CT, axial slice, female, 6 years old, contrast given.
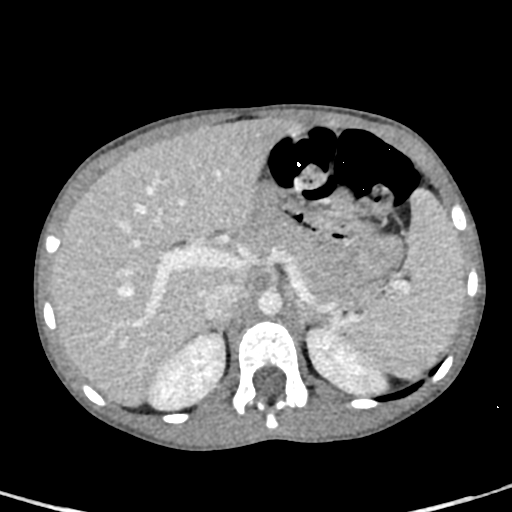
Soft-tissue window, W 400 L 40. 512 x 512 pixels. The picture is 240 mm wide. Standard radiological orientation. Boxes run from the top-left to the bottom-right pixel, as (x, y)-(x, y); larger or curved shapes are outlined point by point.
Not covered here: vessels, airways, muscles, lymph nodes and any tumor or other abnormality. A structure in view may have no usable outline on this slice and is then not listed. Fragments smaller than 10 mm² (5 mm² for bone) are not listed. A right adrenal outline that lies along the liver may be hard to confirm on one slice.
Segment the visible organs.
Liver at outline (272, 117) (296, 118) (304, 126) (299, 132) (281, 134) (269, 146) (257, 173) (245, 222) (234, 228) (179, 241) (167, 252) (167, 262) (173, 271) (193, 266) (225, 266) (245, 269) (247, 275) (238, 281) (219, 285) (211, 292) (200, 326) (151, 373) (144, 403) (133, 408) (117, 405) (83, 375) (68, 354) (54, 310) (51, 277) (73, 205) (97, 178) (145, 146) (207, 126). Right kidney at outline (208, 333) (217, 334) (224, 342) (224, 369) (219, 380) (203, 397) (187, 407) (176, 410) (160, 410) (153, 407) (148, 396) (154, 373) (187, 342). Right adrenal gland at (197, 319)-(225, 336). The stomach is at outline (262, 181) (275, 185) (294, 201) (318, 213) (346, 221) (367, 219) (381, 233) (400, 236) (404, 246) (401, 265) (395, 271) (373, 279) (347, 277) (331, 266) (294, 227) (280, 220) (259, 223) (253, 231) (252, 242) (245, 240) (236, 231) (248, 222). The spinal canal is at outline (263, 365) (276, 366) (283, 371) (285, 375) (285, 382) (282, 390) (279, 393) (272, 395) (264, 395) (258, 392) (254, 387) (254, 372). The pancreas is at outline (272, 222) (284, 224) (292, 229) (323, 262) (347, 280) (371, 283) (383, 278) (399, 293) (400, 298) (389, 307) (367, 313) (343, 311) (323, 305) (313, 295) (288, 250) (271, 249) (267, 255) (259, 250) (256, 230) (261, 225). Large intestine at outline (312, 124) (370, 130) (419, 166) (423, 177) (421, 184) (403, 205) (382, 218) (336, 217) (299, 201) (270, 179) (264, 170) (264, 161) (273, 143) (281, 136) (300, 134). The left adrenal gland is at outline (296, 298) (310, 310) (326, 317) (327, 319) (326, 321) (320, 323) (307, 322) (305, 324) (303, 334) (299, 340) (298, 338) (300, 325) (294, 306) (294, 300). Left kidney at outline (318, 327) (335, 332) (346, 339) (383, 374) (389, 384) (389, 389) (370, 395) (352, 395) (325, 378) (312, 364) (306, 343) (307, 332). Spleen: outline (419, 188) (426, 189) (438, 200) (455, 228) (464, 263) (465, 294) (459, 326) (444, 353) (424, 372) (401, 378) (375, 364) (345, 332) (405, 300) (412, 293) (405, 256) (412, 218) (410, 199). The left lung is at (386, 385)-(415, 398). The bones are at (44, 303)-(55, 328); (46, 236)-(59, 252); (83, 386)-(104, 405); (164, 414)-(187, 423); outline (266, 321) (283, 326) (292, 339) (296, 352) (297, 369) (307, 394) (306, 400) (302, 406) (285, 404) (278, 408) (277, 404) (280, 401) (286, 401) (287, 377) (275, 363) (268, 363) (253, 372) (251, 382) (255, 395) (250, 402) (244, 405) (243, 413) (239, 413) (233, 402) (240, 384) (239, 345) (250, 328); (255, 402)-(263, 410); (266, 414)-(277, 427); (351, 399)-(376, 408); (433, 357)-(452, 380); (452, 206)-(465, 229); (467, 271)-(477, 295). Skin surface at outline (272, 104) (327, 105) (382, 116) (406, 126) (432, 148) (465, 199) (481, 246) (485, 300) (471, 349) (456, 376) (434, 399) (397, 423) (354, 439) (330, 442) (272, 440) (228, 449) (193, 451) (152, 443) (117, 429) (90, 413) (73, 397) (54, 371) (40, 340) (34, 311) (34, 262) (50, 208) (64, 184) (87, 157) (127, 132) (186, 112).